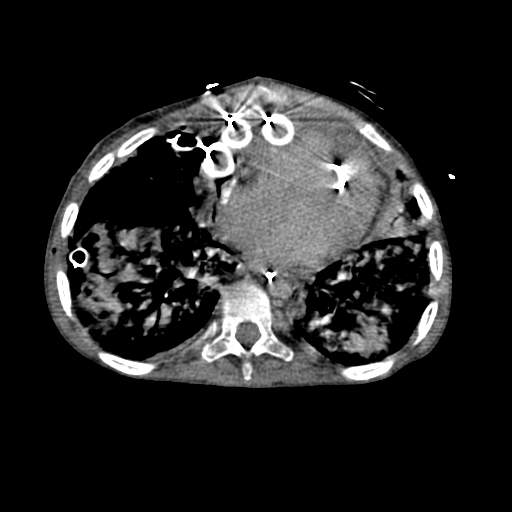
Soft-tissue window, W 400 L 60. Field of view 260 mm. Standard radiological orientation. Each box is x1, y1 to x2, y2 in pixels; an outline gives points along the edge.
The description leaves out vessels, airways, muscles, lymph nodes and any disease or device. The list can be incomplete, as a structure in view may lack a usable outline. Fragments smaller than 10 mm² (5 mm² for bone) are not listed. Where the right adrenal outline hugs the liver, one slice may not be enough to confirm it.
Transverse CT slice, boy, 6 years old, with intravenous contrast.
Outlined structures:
[{"structure": "spinal canal", "location": ["x1=236 y1=321 x2=258 y2=342"]},
{"structure": "right lung", "location": ["x1=68 y1=266 x2=84 y2=294", "outline [156, 136, 163, 137, 177, 155, 194, 149, 201, 149, 204, 153, 192, 179, 199, 201, 188, 209, 197, 227, 205, 231, 209, 239, 191, 251, 190, 264, 174, 259, 166, 263, 162, 260, 161, 230, 153, 226, 119, 227, 96, 221, 79, 239, 74, 236, 76, 220, 89, 190, 114, 168, 135, 157, 139, 147]", "x1=82 y1=316 x2=88 y2=323", "x1=83 y1=234 x2=94 y2=246", "outline [172, 268, 176, 276, 163, 293, 164, 298, 168, 297, 170, 290, 180, 288, 187, 280, 195, 281, 197, 290, 202, 294, 206, 292, 217, 294, 217, 301, 206, 322, 196, 332, 173, 347, 143, 359, 124, 357, 104, 348, 94, 338, 91, 330, 106, 334, 117, 326, 122, 326, 126, 329, 138, 328, 144, 336, 151, 331, 157, 334, 163, 333, 175, 319, 179, 320, 186, 312, 192, 311, 187, 299, 162, 301, 159, 304, 154, 302, 148, 286]", "x1=220 y1=263 x2=229 y2=269"], "area": "35.5 cm²"},
{"structure": "left lung", "location": ["outline [419, 230, 426, 233, 428, 251, 427, 304, 409, 341, 401, 349, 380, 360, 344, 366, 330, 363, 313, 346, 294, 336, 294, 322, 304, 311, 304, 283, 314, 273, 333, 262, 348, 259, 353, 250, 364, 244] with a hole [368, 322, 375, 324, 384, 336, 383, 347, 369, 355, 347, 349, 342, 336, 359, 331]"], "area": "31.6 cm²"},
{"structure": "heart", "location": ["outline [245, 104, 293, 106, 330, 118, 360, 141, 379, 170, 383, 186, 381, 199, 364, 234, 349, 251, 314, 271, 303, 273, 270, 261, 247, 261, 228, 246, 217, 231, 215, 213, 218, 198, 230, 177, 207, 175, 201, 162, 206, 150, 218, 137, 222, 117]"], "area": "59.1 cm²"},
{"structure": "esophagus", "location": ["x1=257 y1=264 x2=282 y2=287"], "area": "1.2 cm²"},
{"structure": "bones", "location": ["x1=57 y1=272 x2=69 y2=312", "x1=62 y1=204 x2=77 y2=235", "x1=90 y1=154 x2=113 y2=179", "outline [102, 354, 110, 354, 125, 360, 148, 364, 151, 366, 151, 368, 145, 373, 127, 373, 105, 362, 101, 357]", "outline [149, 129, 152, 130, 152, 134, 147, 139, 125, 155, 118, 154, 119, 149, 125, 142, 136, 134]", "outline [249, 287, 259, 290, 266, 296, 270, 312, 270, 331, 280, 344, 290, 350, 290, 353, 286, 358, 268, 352, 252, 355, 250, 359, 251, 373, 246, 376, 242, 368, 242, 359, 238, 355, 225, 353, 208, 360, 202, 354, 204, 348, 222, 333, 224, 306, 230, 295, 239, 288] with a hole [246, 320, 255, 323, 261, 334, 249, 351, 246, 351, 235, 338, 237, 325]", "x1=344 y1=361 x2=391 y2=379", "x1=361 y1=125 x2=388 y2=149", "x1=414 y1=185 x2=432 y2=217", "outline [433, 303, 437, 305, 437, 310, 433, 321, 425, 335, 418, 339, 418, 327, 422, 315, 424, 311]", "x1=430 y1=243 x2=442 y2=277"]},
{"structure": "skin surface", "location": ["outline [256, 77, 302, 86, 359, 108, 386, 129, 413, 159, 437, 204, 450, 253, 451, 301, 439, 339, 426, 354, 383, 379, 299, 387, 226, 387, 140, 379, 113, 371, 82, 355, 56, 327, 44, 290, 44, 261, 50, 229, 75, 172, 101, 139, 132, 118]"]}]